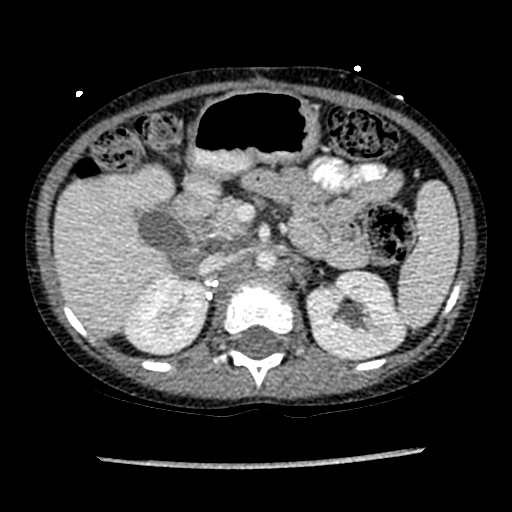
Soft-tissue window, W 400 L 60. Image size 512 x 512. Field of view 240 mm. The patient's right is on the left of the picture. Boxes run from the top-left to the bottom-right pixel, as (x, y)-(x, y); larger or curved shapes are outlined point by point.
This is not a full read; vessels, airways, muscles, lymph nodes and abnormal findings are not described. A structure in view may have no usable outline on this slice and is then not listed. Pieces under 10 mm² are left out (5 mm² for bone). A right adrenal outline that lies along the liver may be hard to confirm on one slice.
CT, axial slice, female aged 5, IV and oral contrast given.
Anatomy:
[{"structure": "spinal canal", "location": ["(242, 326)-(274, 357)"]},
{"structure": "liver", "location": ["outline (146, 164) (166, 173) (173, 180) (175, 190) (158, 207) (141, 209) (136, 226) (144, 239) (166, 256) (169, 263) (132, 294) (123, 319) (114, 332) (96, 335) (79, 323) (60, 280) (54, 249) (54, 208) (61, 191) (73, 180) (103, 174) (130, 174)"]},
{"structure": "gallbladder", "location": ["(138, 211)-(195, 257)"]},
{"structure": "spleen", "location": ["outline (427, 179) (444, 184) (453, 197) (459, 231) (458, 261) (447, 293) (436, 312) (422, 326) (412, 328) (400, 313) (398, 290) (405, 262) (416, 241) (416, 203)"]},
{"structure": "stomach", "location": ["outline (258, 90) (294, 93) (315, 103) (320, 122) (315, 154) (300, 165) (268, 162) (226, 177) (190, 168) (186, 157) (204, 104) (213, 98)"]},
{"structure": "pancreas", "location": ["(237, 169)-(294, 201)"]},
{"structure": "duodenum", "location": ["(176, 175)-(218, 216)"]},
{"structure": "small intestine", "location": ["outline (326, 155) (382, 164) (398, 172) (400, 177) (394, 190) (372, 202) (363, 213) (364, 260) (358, 265) (332, 265) (315, 215) (294, 203) (296, 196) (288, 170) (305, 166)"]},
{"structure": "large intestine", "location": ["outline (151, 110) (166, 110) (178, 118) (182, 132) (174, 146) (155, 154) (136, 167) (80, 178) (73, 175) (78, 158) (99, 138)", "outline (336, 105) (361, 108) (380, 115) (397, 129) (399, 134) (397, 145) (388, 154) (373, 162) (362, 163) (346, 157) (334, 145) (326, 129) (328, 113)", "outline (387, 202) (399, 204) (410, 214) (414, 223) (414, 235) (409, 248) (400, 260) (392, 265) (381, 266) (377, 264) (366, 246) (364, 221) (367, 213) (372, 208)"]},
{"structure": "right kidney", "location": ["outline (166, 272) (202, 282) (208, 292) (208, 306) (201, 326) (190, 343) (169, 353) (155, 354) (133, 345) (125, 336) (122, 326) (128, 306) (137, 292) (150, 279)"]},
{"structure": "left kidney", "location": ["outline (347, 271) (369, 272) (387, 283) (394, 310) (404, 325) (405, 335) (400, 346) (375, 357) (351, 360) (330, 353) (318, 344) (309, 318) (307, 297) (320, 286) (333, 286)"]},
{"structure": "bones", "location": ["(64, 308)-(85, 334)", "(143, 361)-(170, 371)", "(214, 356)-(225, 364)", "(225, 284)-(292, 333)", "outline (235, 351) (240, 352) (253, 360) (262, 360) (275, 353) (281, 354) (282, 357) (277, 365) (270, 367) (266, 371) (260, 384) (258, 385) (251, 372) (246, 366) (236, 365) (234, 363) (232, 352)", "(357, 360)-(384, 370)", "(445, 286)-(459, 311)"]},
{"structure": "skin surface", "location": ["outline (244, 66) (325, 66) (357, 74) (397, 95) (425, 116) (452, 143) (469, 167) (485, 212) (485, 273) (475, 311) (461, 343) (452, 356) (428, 377) (380, 397) (341, 405) (180, 408) (143, 400) (101, 383) (63, 351) (45, 325) (30, 289) (24, 233) (30, 194) (50, 155) (87, 117) (134, 88) (180, 72)"]}]